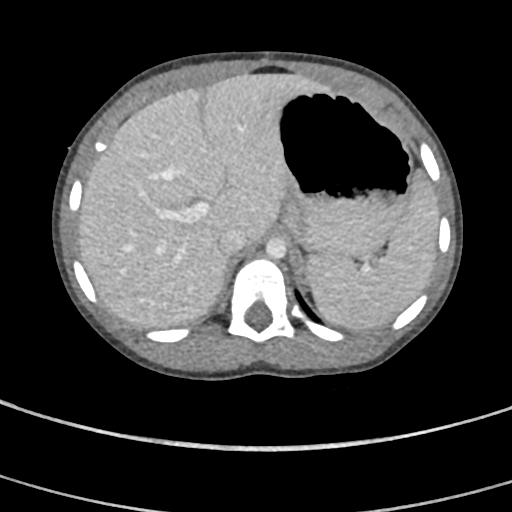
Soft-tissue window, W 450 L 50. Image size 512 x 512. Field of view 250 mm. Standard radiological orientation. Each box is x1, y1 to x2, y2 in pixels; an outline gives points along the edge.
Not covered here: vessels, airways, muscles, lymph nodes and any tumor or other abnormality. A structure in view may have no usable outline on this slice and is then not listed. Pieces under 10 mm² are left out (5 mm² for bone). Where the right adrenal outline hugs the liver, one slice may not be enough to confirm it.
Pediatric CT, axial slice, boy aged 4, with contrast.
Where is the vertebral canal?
At x1=244 y1=302 x2=272 y2=330.
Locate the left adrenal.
At x1=290 y1=248 x2=303 y2=276.
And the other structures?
- Liver: outline [250, 74, 301, 75, 325, 87, 293, 93, 280, 103, 275, 112, 275, 139, 287, 178, 279, 211, 257, 239, 250, 238, 240, 229, 228, 229, 219, 237, 218, 246, 225, 260, 224, 280, 214, 302, 199, 317, 174, 327, 151, 328, 118, 316, 95, 289, 79, 243, 83, 197, 96, 163, 121, 126, 141, 109, 176, 92, 191, 88, 205, 90, 216, 82]
- Spleen: outline [416, 169, 424, 172, 430, 181, 439, 216, 434, 260, 423, 289, 401, 312, 379, 325, 355, 328, 326, 318, 318, 310, 314, 298, 307, 267, 308, 255, 329, 252, 361, 264, 382, 258, 403, 213]
- Stomach: outline [310, 91, 340, 92, 355, 97, 401, 136, 411, 154, 407, 194, 397, 221, 381, 246, 357, 257, 331, 250, 307, 249, 304, 244, 304, 207, 282, 159, 276, 119, 284, 102]
- Pancreas: x1=282 y1=198 x2=303 y2=230
- Bone: x1=69 y1=181 x2=81 y2=210; x1=74 y1=262 x2=95 y2=301; x1=148 y1=329 x2=188 y2=342; outline [260, 259, 274, 264, 283, 277, 286, 298, 285, 315, 293, 329, 291, 337, 275, 335, 262, 341, 256, 341, 229, 331, 232, 322, 232, 297, 236, 277, 247, 264] with a hole [259, 297, 264, 299, 273, 317, 272, 323, 260, 333, 243, 321, 244, 312]; x1=292 y1=306 x2=303 y2=317; x1=306 y1=320 x2=342 y2=341; outline [422, 296, 425, 296, 426, 299, 419, 312, 405, 325, 399, 328, 395, 328, 393, 325, 398, 316]; x1=421 y1=144 x2=439 y2=180; x1=439 y1=218 x2=450 y2=251
- Body surface (skin): outline [234, 51, 317, 54, 372, 70, 407, 96, 443, 146, 461, 204, 463, 232, 457, 273, 433, 319, 404, 347, 375, 367, 356, 373, 304, 378, 253, 375, 196, 381, 170, 377, 139, 365, 110, 345, 85, 320, 66, 290, 54, 254, 51, 215, 62, 163, 80, 130, 119, 88, 141, 72, 185, 56]